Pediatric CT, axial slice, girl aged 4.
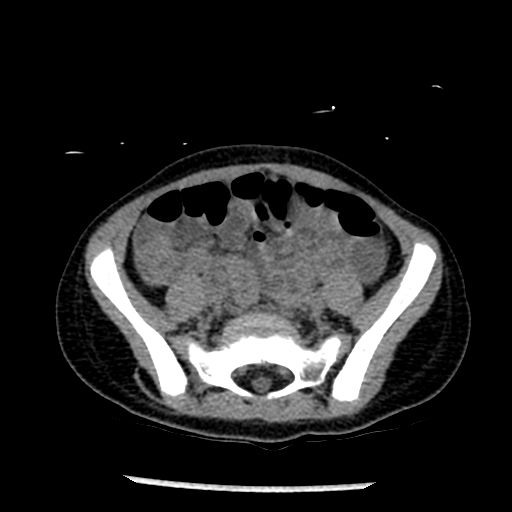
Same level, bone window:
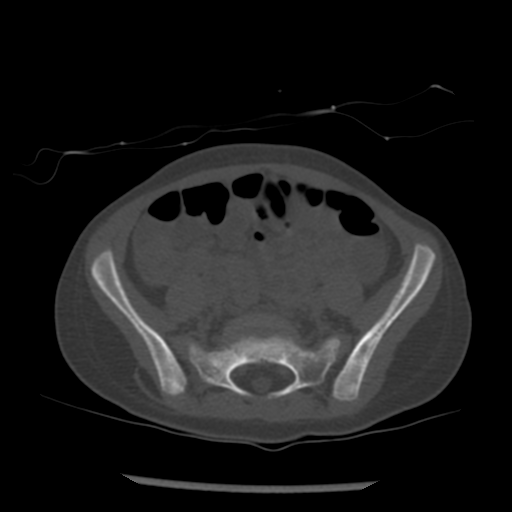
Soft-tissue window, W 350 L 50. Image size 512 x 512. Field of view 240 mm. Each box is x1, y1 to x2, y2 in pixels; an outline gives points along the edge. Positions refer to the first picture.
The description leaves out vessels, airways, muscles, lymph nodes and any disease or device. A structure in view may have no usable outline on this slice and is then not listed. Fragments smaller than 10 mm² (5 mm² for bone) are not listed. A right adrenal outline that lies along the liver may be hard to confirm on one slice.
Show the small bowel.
Outline [253, 171, 276, 172, 319, 186, 340, 188, 367, 200, 379, 215, 385, 233, 386, 263, 380, 276, 372, 282, 354, 278, 324, 282, 320, 293, 327, 307, 320, 311, 285, 307, 271, 300, 260, 288, 253, 262, 236, 252, 221, 253, 217, 257, 219, 266, 228, 277, 227, 287, 223, 290, 211, 284, 207, 270, 183, 273, 168, 285, 132, 240, 135, 226, 149, 203, 173, 188, 224, 180].
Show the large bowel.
Outline [134, 250, 138, 252, 159, 275, 162, 280, 162, 283, 160, 285, 149, 286, 142, 281, 134, 264]; x1=220 y1=255 x2=259 y2=304.
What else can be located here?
- Bone: outline [105, 250, 110, 250, 113, 255, 119, 279, 132, 307, 162, 337, 175, 357, 185, 377, 182, 392, 171, 395, 161, 388, 156, 368, 143, 338, 92, 277, 92, 263]; outline [250, 336, 289, 338, 303, 350, 312, 352, 318, 351, 331, 338, 336, 338, 339, 346, 335, 359, 325, 372, 321, 383, 301, 387, 277, 397, 269, 396, 282, 390, 295, 379, 294, 373, 284, 365, 261, 360, 236, 367, 230, 377, 239, 388, 248, 393, 241, 395, 205, 381, 190, 360, 189, 348, 192, 344, 204, 352, 217, 352, 241, 338]; outline [417, 244, 428, 246, 435, 255, 427, 279, 415, 297, 381, 337, 369, 360, 357, 396, 351, 400, 337, 399, 333, 395, 334, 381, 356, 343, 384, 313, 400, 287]
- Body surface (skin): outline [226, 144, 281, 144, 326, 154, 364, 176, 443, 235, 461, 270, 471, 323, 463, 358, 449, 382, 436, 395, 420, 405, 351, 433, 317, 435, 279, 443, 234, 443, 195, 437, 129, 413, 99, 395, 74, 372, 58, 341, 56, 294, 64, 267, 81, 234, 105, 208, 165, 166, 193, 152]